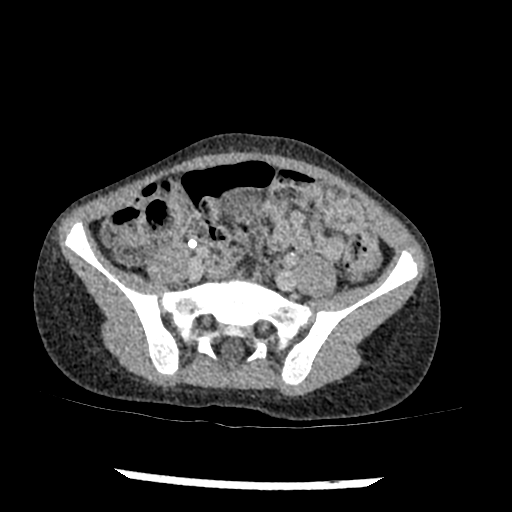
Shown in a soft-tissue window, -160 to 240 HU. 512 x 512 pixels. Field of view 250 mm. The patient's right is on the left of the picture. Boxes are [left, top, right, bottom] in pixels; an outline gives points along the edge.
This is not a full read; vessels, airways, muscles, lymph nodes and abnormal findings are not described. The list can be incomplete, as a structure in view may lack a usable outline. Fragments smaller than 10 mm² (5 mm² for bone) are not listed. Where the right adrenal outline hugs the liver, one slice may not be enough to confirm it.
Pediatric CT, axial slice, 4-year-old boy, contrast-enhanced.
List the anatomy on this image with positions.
Large intestine: outline 124,207 138,207 141,215 135,222 137,233 144,239 159,242 162,245 162,250 151,261 145,264 127,266 118,263 104,247 100,238 101,225 107,214 112,210; outline 250,159 313,177 316,180 314,199 311,206 303,210 288,201 262,200 260,193 250,188 226,192 220,200 221,216 229,224 246,226 251,242 231,273 209,279 203,272 203,265 211,250 207,244 186,236 188,202 179,177 188,170; outline 353,233 359,234 364,242 376,248 381,253 381,262 378,268 372,274 358,280 347,279 342,271 342,253 350,236. Small intestine: outline 162,176 169,176 177,183 186,204 183,220 183,239 175,246 164,245 162,241 144,237 137,228 137,223 142,216 142,209 138,205 129,205 130,201 145,186; outline 318,178 339,186 361,203 373,225 376,245 353,231 345,241 339,260 333,261 318,253 275,252 253,240 250,225 258,216 262,203 280,201 307,212 316,198. Urinary bladder at outline 237,190 250,190 257,193 259,196 259,209 257,214 248,223 233,223 226,220 223,216 222,200 224,196 230,192. Bones: outline 76,223 81,223 87,242 96,259 115,279 135,292 157,297 161,323 173,338 177,348 177,368 173,373 162,373 156,368 149,353 142,323 127,296 106,275 66,245 66,238; outline 231,281 248,282 271,290 288,301 307,307 311,314 282,347 278,328 269,320 261,318 247,326 234,325 241,335 231,334 227,333 230,324 219,321 212,313 195,316 185,338 174,321 173,314 162,304 164,293 179,292 206,283; [198, 336, 215, 358]; [248, 342, 266, 360]; outline 403,251 409,253 416,264 416,275 393,289 359,305 343,317 320,346 305,377 296,384 287,383 282,376 286,358 294,346 307,336 315,321 316,314 319,311 345,309 375,291 391,273. The skin surface is at outline 228,133 285,137 317,148 394,205 425,240 433,261 439,295 438,337 423,379 397,405 361,417 288,421 234,408 121,401 77,385 48,355 36,323 33,291 42,246 60,214 80,198 195,142.